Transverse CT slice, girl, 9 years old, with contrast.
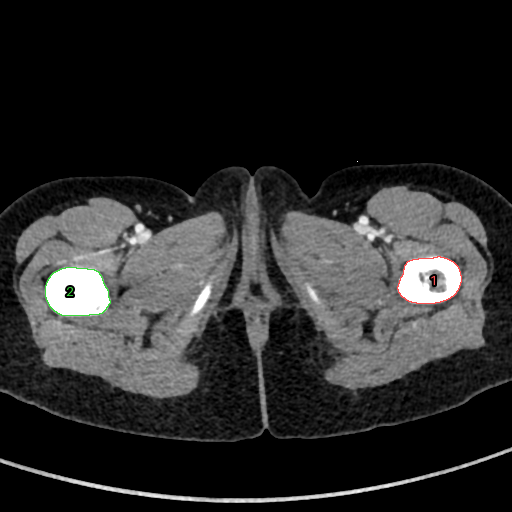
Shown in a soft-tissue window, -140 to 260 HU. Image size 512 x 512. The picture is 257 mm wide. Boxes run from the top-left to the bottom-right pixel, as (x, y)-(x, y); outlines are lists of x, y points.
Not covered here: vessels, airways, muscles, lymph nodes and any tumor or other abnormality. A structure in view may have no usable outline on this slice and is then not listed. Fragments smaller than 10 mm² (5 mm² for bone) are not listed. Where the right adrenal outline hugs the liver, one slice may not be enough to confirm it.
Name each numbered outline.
1: upper left femur
2: upper right femur
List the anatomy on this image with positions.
| Organ or tissue | Where |
|---|---|
| Upper right femur | outline (65, 267) (94, 269) (99, 272) (108, 290) (110, 300) (110, 303) (102, 313) (61, 315) (49, 306) (45, 297) (46, 282) (53, 272) |
| Upper left femur | (397, 256)-(461, 303) |
| Remaining bones | (194, 288)-(209, 311) |
| Body surface (skin) | outline (404, 163) (452, 166) (476, 176) (510, 198) (510, 384) (431, 417) (354, 435) (317, 440) (257, 437) (213, 444) (159, 441) (107, 431) (57, 417) (1, 395) (0, 212) (1, 208) (26, 192) (53, 180) (77, 176) (140, 176) (192, 188) (228, 167) (279, 168) (310, 188) (344, 168) |